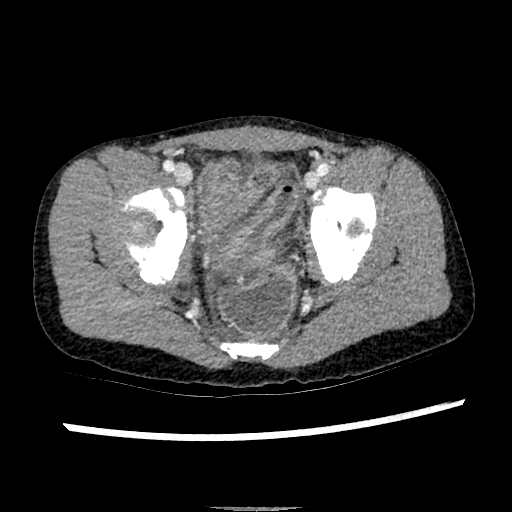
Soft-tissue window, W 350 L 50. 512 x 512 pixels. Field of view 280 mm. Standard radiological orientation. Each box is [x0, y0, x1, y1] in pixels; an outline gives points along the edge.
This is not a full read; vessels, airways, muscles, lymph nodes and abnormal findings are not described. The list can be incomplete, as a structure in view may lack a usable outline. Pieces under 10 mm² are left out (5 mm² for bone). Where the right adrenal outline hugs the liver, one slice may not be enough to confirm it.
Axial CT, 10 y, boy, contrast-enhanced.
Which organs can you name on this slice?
Right femoral head, small intestine, rectum and large intestine.
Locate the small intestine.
Outline 228,156 248,161 287,161 291,163 292,171 249,215 225,234 209,235 200,218 197,178 210,161.
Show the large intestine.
Outline 288,181 297,186 299,203 292,217 273,237 273,260 253,272 230,276 225,272 220,258 225,237 233,228 245,221 279,185.
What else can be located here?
- Right femoral head: [132, 221, 143, 232]
- Rectum: outline 289,232 293,233 291,258 297,280 297,298 293,313 277,335 266,339 249,336 231,325 222,315 218,306 218,294 224,286 248,284 256,274 272,265 276,261 277,237
- Other bones: outline 154,188 161,191 171,212 181,210 184,213 187,230 185,243 174,274 171,279 157,284 146,282 141,277 139,262 131,255 129,248 132,245 141,248 153,246 164,226 163,222 145,207 129,204 125,208 133,196; [168, 188, 184, 206]; outline 225,343 254,343 259,345 277,345 278,349 265,359 263,359 260,355 245,356 240,354 237,354 236,357 233,358 227,351 220,347 222,344; outline 333,187 351,193 369,193 374,201 376,217 370,232 372,238 369,246 357,263 355,272 348,280 341,278 330,282 321,270 311,239 310,222 314,207 323,204 322,200 328,188
- Skin surface: outline 247,115 288,118 388,142 410,153 429,169 453,211 473,281 473,314 461,335 440,347 361,375 318,383 286,383 251,389 180,384 124,375 74,358 49,339 40,324 34,302 33,244 40,202 55,173 80,152 103,142 206,120